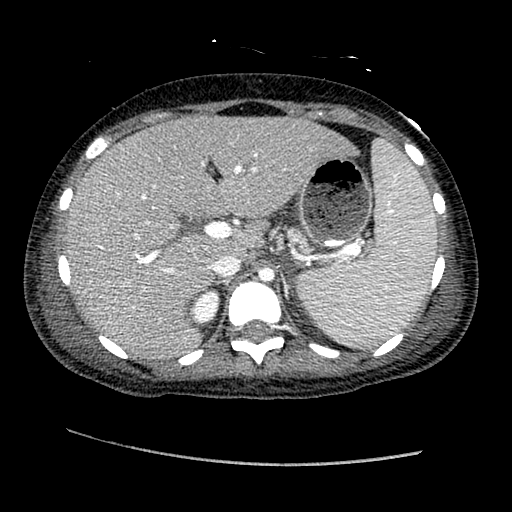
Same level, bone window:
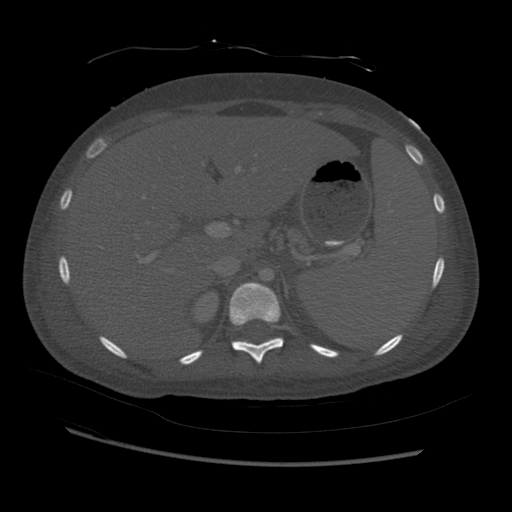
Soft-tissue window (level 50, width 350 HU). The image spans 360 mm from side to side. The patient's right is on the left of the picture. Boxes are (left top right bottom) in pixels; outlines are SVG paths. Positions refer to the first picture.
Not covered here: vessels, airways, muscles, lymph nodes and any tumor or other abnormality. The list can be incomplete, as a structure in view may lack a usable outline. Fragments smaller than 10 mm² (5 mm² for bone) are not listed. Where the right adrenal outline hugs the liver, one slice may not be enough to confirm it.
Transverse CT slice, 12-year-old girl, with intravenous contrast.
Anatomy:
The spinal canal is at (242 319 271 343). Liver at outline M198 115L285 116L309 120L342 135L359 153L356 156L331 155L318 161L257 236L248 240L253 245L249 258L195 296L190 315L200 339L194 348L166 359L140 358L93 327L82 312L67 249L72 206L85 175L110 147L155 124Z. The spleen is at outline M374 138L396 148L421 175L433 210L437 243L429 285L411 321L379 345L356 348L334 339L309 317L296 291V281L309 269L343 266L370 248L375 214L371 166Z. Stomach at outline M334 158H349L361 167L369 184L371 208L366 223L353 238L339 246H325L317 243L305 228L301 217V199L304 185L312 171L323 162Z. The pancreas is at outline M290 228L296 229L303 236L302 241L305 245L304 247L292 241L289 238L288 230Z. Left adrenal gland at outline M280 271L282 272L286 284L293 289V293L291 289H287L288 299H286L285 297L284 282L281 277Z. The right kidney is at (191 291 217 324). The bones are at (58 256 70 283); (60 189 72 209); outline M99 138L106 142V146L98 154L89 158L86 155V152L90 146Z; outline M100 336H104L119 346L127 356L123 358L112 353L102 344L99 339Z; outline M197 350H201L202 353L195 361L190 364H182L179 361L180 358L183 356Z; (228 282 280 325); outline M275 337L282 338L283 344L279 348L269 349L264 354L262 360L259 363L247 352L234 349L231 344L235 340H246L254 344H260Z; outline M312 343L335 350L338 354L333 358L320 355L310 347V344Z; outline M397 334L402 335V338L397 345L389 351L380 355L374 354L375 351L381 345Z; outline M407 144L413 146L422 155L423 162L421 164H417L408 155L405 150V146Z; (431 257 444 287); (433 193 445 213). The skin surface is at outline M234 72L296 74L353 86L411 119L437 149L465 206L478 272L477 299L469 325L458 343L437 363L412 375L354 391L305 399H218L193 395L138 397L70 371L45 347L26 308L24 257L40 197L59 161L91 125L132 96L181 78Z.